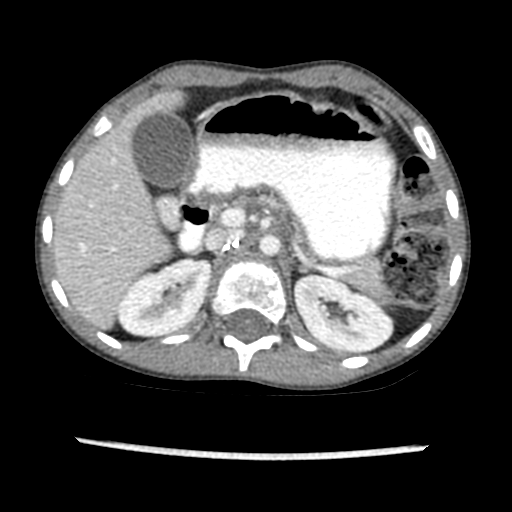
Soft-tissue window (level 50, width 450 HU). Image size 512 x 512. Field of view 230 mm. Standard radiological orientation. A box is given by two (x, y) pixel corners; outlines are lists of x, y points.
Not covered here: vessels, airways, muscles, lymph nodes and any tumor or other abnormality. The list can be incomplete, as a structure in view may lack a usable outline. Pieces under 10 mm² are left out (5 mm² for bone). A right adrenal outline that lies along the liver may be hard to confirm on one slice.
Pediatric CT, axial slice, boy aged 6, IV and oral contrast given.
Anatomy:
Spinal canal: (227, 310)-(265, 342). Liver: outline (168, 91) (184, 91) (187, 94) (184, 104) (179, 108) (151, 110) (140, 116) (130, 128) (127, 147) (131, 165) (147, 192) (173, 252) (168, 259) (148, 267) (128, 284) (118, 300) (112, 326) (102, 329) (81, 315) (58, 277) (54, 257) (58, 214) (74, 172) (88, 151) (133, 107) (151, 96). Gallbladder: outline (160, 111) (172, 113) (181, 118) (193, 138) (193, 152) (188, 170) (181, 182) (174, 187) (162, 187) (145, 179) (136, 169) (131, 154) (131, 138) (137, 123) (149, 114). Stomach at outline (278, 91) (339, 106) (371, 125) (390, 147) (396, 161) (391, 220) (387, 237) (374, 254) (347, 262) (327, 261) (312, 255) (295, 216) (271, 189) (241, 189) (226, 200) (207, 200) (189, 194) (196, 132) (203, 119) (240, 98). Pancreas at outline (255, 197) (268, 198) (284, 205) (295, 221) (303, 241) (301, 243) (298, 241) (292, 223) (283, 211) (276, 207) (260, 203) (256, 200); outline (371, 258) (376, 258) (379, 261) (383, 277) (391, 290) (390, 296) (385, 299) (370, 296) (346, 283) (339, 277) (342, 274) (349, 272) (356, 264). Duodenum: (178, 199)-(216, 253). The large intestine is at (154, 194)-(177, 232); (313, 90)-(327, 98); outline (355, 101) (366, 101) (376, 106) (390, 120) (392, 125) (390, 129) (383, 132) (368, 120) (353, 112) (350, 108) (350, 104); outline (414, 153) (423, 155) (430, 166) (450, 238) (450, 256) (441, 297) (426, 309) (394, 303) (392, 286) (382, 268) (394, 237) (400, 168) (405, 158). The left adrenal gland is at (288, 253)-(304, 272). Right kidney: outline (182, 259) (208, 260) (210, 263) (207, 291) (197, 313) (185, 325) (164, 335) (140, 337) (130, 334) (117, 317) (118, 308) (128, 288) (142, 274) (156, 272). The left kidney is at outline (307, 275) (337, 280) (350, 290) (371, 299) (390, 317) (393, 323) (391, 335) (377, 347) (361, 352) (335, 349) (315, 338) (298, 314) (294, 301) (294, 285). Skeleton: (42, 216)-(52, 242); (51, 280)-(68, 306); (58, 160)-(73, 185); (94, 116)-(111, 135); (97, 332)-(121, 348); (162, 334)-(189, 344); outline (240, 262) (262, 263) (271, 268) (277, 275) (285, 305) (284, 311) (276, 323) (250, 307) (241, 307) (229, 313) (220, 313) (214, 308) (214, 299) (226, 270) (233, 264); outline (226, 335) (231, 335) (244, 344) (250, 344) (264, 336) (270, 335) (278, 336) (280, 339) (279, 341) (274, 341) (267, 349) (263, 348) (255, 351) (249, 360) (247, 368) (241, 371) (239, 368) (240, 366) (238, 353) (233, 347) (227, 346) (224, 343) (224, 337); (294, 336)-(316, 351); (342, 356)-(367, 368); (405, 323)-(431, 347); (414, 126)-(435, 159); (446, 190)-(458, 218); (449, 255)-(461, 285). Outer skin contour at outline (190, 59) (258, 67) (315, 60) (349, 62) (384, 80) (427, 120) (445, 149) (461, 186) (469, 222) (470, 256) (467, 279) (455, 311) (437, 337) (419, 354) (390, 371) (346, 387) (298, 391) (237, 381) (176, 381) (143, 375) (93, 353) (61, 325) (42, 292) (34, 251) (36, 215) (48, 178) (68, 144) (102, 105) (155, 68).